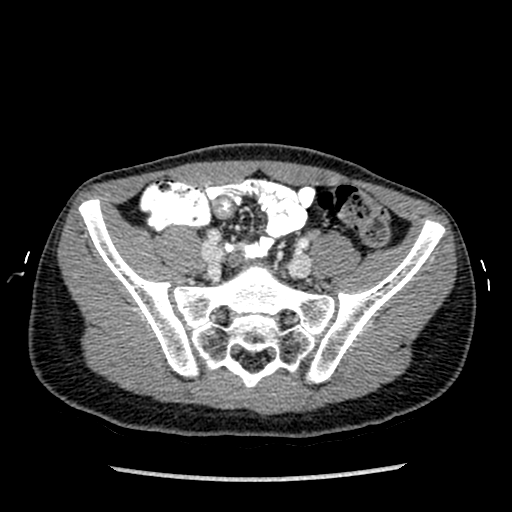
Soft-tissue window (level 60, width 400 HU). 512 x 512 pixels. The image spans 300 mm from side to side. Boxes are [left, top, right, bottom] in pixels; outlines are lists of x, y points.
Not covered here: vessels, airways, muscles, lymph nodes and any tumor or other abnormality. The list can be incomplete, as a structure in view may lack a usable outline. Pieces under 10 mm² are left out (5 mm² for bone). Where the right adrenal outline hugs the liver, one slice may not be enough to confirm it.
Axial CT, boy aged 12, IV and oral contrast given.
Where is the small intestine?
Outline 249,178 275,182 296,192 300,188 311,187 315,189 315,194 306,209 307,217 303,227 278,238 269,248 267,255 233,267 227,261 224,242 244,239 254,242 261,236 266,236 268,217 253,199 244,196 233,218 218,219 212,212 204,188 236,184.
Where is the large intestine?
Outline 160,178 169,178 198,186 207,198 211,218 209,226 195,228 180,224 168,227 160,233 148,227 147,221 150,214 139,210 140,196 149,182; outline 340,183 351,183 359,186 388,211 390,238 386,245 373,248 363,244 355,229 316,205 315,197 319,193.
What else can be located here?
- Bones: outline 91,199 99,200 105,227 121,258 141,278 170,284 167,289 169,303 185,331 197,368 195,375 181,374 170,365 139,306 96,249 79,210 83,202; outline 255,266 264,268 275,280 293,290 329,296 334,302 334,311 324,328 313,335 313,349 294,371 280,366 248,387 226,366 213,369 208,366 192,341 194,329 178,309 174,290 183,286 220,286 with a hole 234,343 251,350 270,345 277,352 276,358 260,372 250,374 229,356 229,348; outline 426,220 440,224 444,232 425,261 364,324 329,377 318,382 309,379 308,373 321,341 337,318 338,294 359,293 371,289 386,278 409,253
- Skin surface: outline 233,142 280,143 333,154 421,192 450,214 471,260 477,299 467,358 455,381 441,396 416,411 385,423 333,435 307,439 194,438 118,427 66,405 40,382 30,362 27,342 33,278 52,226 70,196 85,181 102,172 195,148